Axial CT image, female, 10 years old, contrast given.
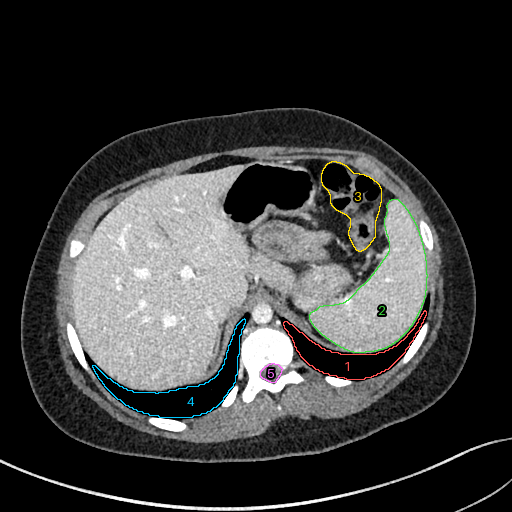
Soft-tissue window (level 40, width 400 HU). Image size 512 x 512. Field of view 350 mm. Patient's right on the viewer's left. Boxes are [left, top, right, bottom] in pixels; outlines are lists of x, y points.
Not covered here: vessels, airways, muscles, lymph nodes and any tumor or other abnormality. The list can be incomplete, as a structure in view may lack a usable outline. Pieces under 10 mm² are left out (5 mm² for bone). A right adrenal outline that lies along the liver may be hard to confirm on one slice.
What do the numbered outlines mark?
1: left lung
2: spleen
3: large intestine
4: right lung
5: spinal canal
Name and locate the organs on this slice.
[{"structure": "liver", "location": ["outline 239,165 243,167 224,190 220,208 248,248 244,265 247,291 238,307 217,325 205,373 195,381 168,388 142,388 121,383 92,360 78,334 73,280 86,244 104,218 135,192 168,178"]},
{"structure": "right lung", "location": ["outline 244,318 245,323 239,336 235,382 216,407 200,415 159,417 137,411 117,399 104,386 92,367 95,365 108,378 134,392 157,393 197,386 218,373 224,363 234,329"]},
{"structure": "right adrenal gland", "location": ["[213, 326, 221, 362]"]},
{"structure": "stomach", "location": ["outline 253,162 281,163 307,169 314,178 315,186 310,206 299,214 269,213 262,223 251,229 243,230 234,225 224,212 224,198 239,174", "[291, 262, 353, 310]"]},
{"structure": "pancreas", "location": ["outline 253,249 292,270 295,276 291,289 287,295 265,282 256,273 249,269 248,264 250,253"]},
{"structure": "small intestine", "location": ["outline 276,219 288,220 312,230 332,230 336,236 330,247 331,256 328,259 317,262 287,262 276,259 259,249 252,242 253,232 267,221"]},
{"structure": "spinal canal", "location": ["[260, 363, 282, 382]"]},
{"structure": "left lung", "location": ["outline 424,310 426,315 423,322 405,352 388,369 364,379 346,379 315,369 300,356 283,325 283,322 287,321 310,340 332,352 375,354 395,346 402,340 414,327"]},
{"structure": "left adrenal gland", "location": ["outline 297,315 304,317 308,321 311,329"]},
{"structure": "spleen", "location": ["outline 391,199 398,199 405,206 421,237 427,274 424,300 412,325 397,341 374,351 349,351 322,335 311,323 309,314 319,306 347,300 385,257 389,242 384,218 386,205"]},
{"structure": "large intestine", "location": ["outline 331,161 346,165 354,173 369,176 381,188 381,202 375,221 375,237 361,251 355,249 349,238 350,219 331,205 330,195 321,182 322,170"]},
{"structure": "bones", "location": ["outline 68,324 70,324 74,329 79,340 86,368 80,363 70,345 67,333", "[70, 240, 83, 256]", "[150, 418, 185, 431]", "[222, 387, 237, 406]", "outline 261,328 277,330 285,335 291,344 292,355 290,362 285,367 279,364 267,363 259,371 259,377 274,384 281,376 293,371 302,380 297,383 286,383 276,392 261,389 251,401 246,402 242,398 242,394 248,384 249,376 241,360 242,344 251,333", "[326, 376, 350, 386]", "outline 424,325 426,325 426,332 422,342 414,354 406,362 404,362 403,359 406,353", "[420, 222, 432, 249]"]},
{"structure": "skin surface", "location": ["outline 268,108 309,108 357,124 408,160 441,197 465,244 475,285 473,334 457,378 438,400 420,413 362,439 312,455 295,454 265,461 230,460 223,463 169,461 112,453 74,439 55,425 38,403 26,372 20,339 22,305 30,269 64,189 90,157 132,132 180,120"]}]